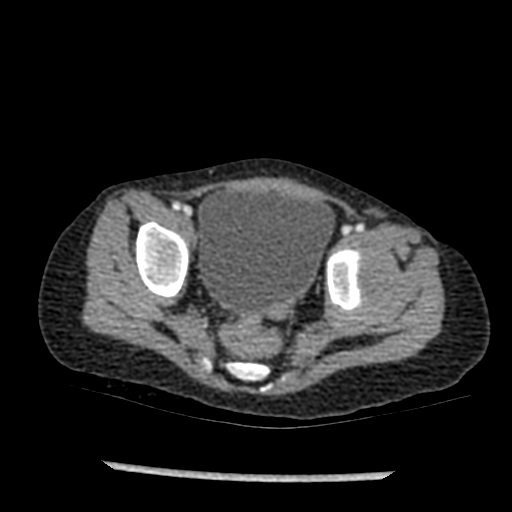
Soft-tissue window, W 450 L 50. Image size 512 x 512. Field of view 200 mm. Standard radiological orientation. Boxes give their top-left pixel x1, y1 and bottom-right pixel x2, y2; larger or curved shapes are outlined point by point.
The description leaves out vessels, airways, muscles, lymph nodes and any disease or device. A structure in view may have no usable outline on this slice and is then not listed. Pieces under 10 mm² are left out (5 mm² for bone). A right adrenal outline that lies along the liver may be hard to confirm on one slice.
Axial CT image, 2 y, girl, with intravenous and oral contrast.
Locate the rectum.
Outline [239, 320, 258, 321, 276, 328, 282, 337, 282, 344, 279, 351, 272, 357, 265, 359, 247, 358, 230, 353, 220, 341, 218, 333, 219, 327, 223, 324, 230, 324].
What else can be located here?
- Bladder: outline [224, 189, 278, 190, 303, 199, 321, 200, 332, 210, 335, 216, 333, 229, 305, 287, 279, 301, 250, 309, 229, 305, 206, 289, 200, 272, 198, 210, 204, 197]
- Bone: outline [149, 222, 155, 222, 177, 234, 187, 250, 186, 272, 180, 288, 172, 296, 163, 296, 150, 290, 139, 272, 136, 261, 136, 242, 140, 228]; x1=204 y1=358 x2=211 y2=368; x1=227 y1=363 x2=269 y2=379; x1=260 y1=384 x2=272 y2=391; outline [346, 249, 356, 252, 358, 256, 356, 261, 357, 268, 355, 277, 356, 287, 359, 291, 359, 301, 351, 309, 344, 309, 339, 304, 332, 302, 327, 282, 328, 260, 333, 254]
- Body surface (skin): outline [248, 158, 285, 160, 334, 176, 392, 206, 454, 248, 475, 273, 489, 316, 487, 345, 475, 365, 456, 383, 440, 391, 347, 415, 296, 421, 232, 413, 149, 383, 113, 375, 95, 378, 61, 363, 42, 335, 38, 294, 46, 262, 64, 229, 99, 194, 122, 182]